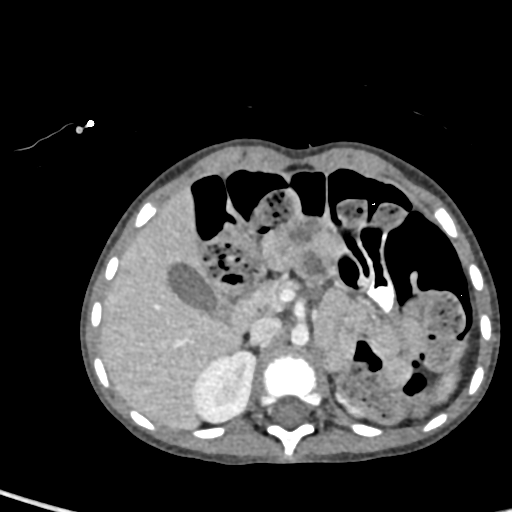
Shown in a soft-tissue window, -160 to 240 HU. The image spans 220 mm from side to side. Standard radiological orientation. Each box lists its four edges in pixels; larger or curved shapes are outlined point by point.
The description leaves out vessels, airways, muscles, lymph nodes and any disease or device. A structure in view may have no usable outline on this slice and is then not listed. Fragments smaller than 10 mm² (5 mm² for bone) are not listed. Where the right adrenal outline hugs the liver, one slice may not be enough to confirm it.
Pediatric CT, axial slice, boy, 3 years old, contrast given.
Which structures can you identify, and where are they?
| Label | Position |
|---|---|
| Vertebral canal | left=272, top=400, right=306, bottom=428 |
| Liver | outline (183, 190) (189, 197) (191, 232) (199, 265) (179, 258) (169, 261) (163, 269) (163, 284) (177, 303) (225, 324) (241, 338) (237, 350) (214, 356) (193, 376) (189, 399) (198, 425) (191, 430) (160, 425) (132, 407) (112, 385) (100, 350) (104, 302) (124, 254) (160, 209) |
| Gallbladder | outline (175, 261) (184, 261) (195, 267) (209, 282) (217, 295) (227, 304) (230, 309) (229, 313) (205, 313) (191, 309) (180, 302) (172, 294) (165, 280) (166, 268) |
| Spleen | outline (456, 365) (460, 367) (461, 376) (448, 400) (442, 404) (433, 405) (430, 408) (429, 413) (424, 417) (411, 417) (414, 408) (432, 391) (444, 373) |
| Pancreas | left=269, top=281, right=300, bottom=312 |
| Duodenum | outline (259, 289) (265, 291) (267, 294) (267, 307) (260, 315) (251, 321) (247, 330) (241, 333) (233, 327) (230, 321) (230, 316) (240, 301) (247, 301) (250, 296) |
| Small bowel | outline (417, 207) (429, 214) (448, 234) (463, 260) (474, 308) (470, 333) (462, 341) (455, 338) (465, 322) (458, 299) (446, 291) (429, 292) (419, 301) (421, 340) (408, 360) (409, 372) (401, 384) (393, 383) (379, 371) (368, 371) (361, 362) (346, 367) (334, 366) (321, 353) (314, 339) (317, 313) (334, 279) (326, 277) (306, 281) (292, 269) (285, 273) (268, 269) (261, 258) (265, 236) (276, 225) (296, 217) (319, 220) (333, 228) (349, 225) (392, 227) |
| Large bowel | outline (337, 166) (387, 180) (410, 194) (415, 205) (392, 225) (349, 223) (335, 226) (305, 215) (280, 221) (261, 240) (259, 272) (254, 287) (235, 302) (228, 301) (202, 267) (193, 231) (190, 183) (198, 176) (225, 174) (237, 168) (253, 167) (285, 173) (291, 170) (329, 171); outline (432, 293) (448, 293) (458, 302) (463, 321) (453, 339) (459, 344) (466, 342) (463, 355) (440, 373) (428, 393) (401, 422) (395, 425) (376, 423) (336, 387) (336, 381) (352, 366) (362, 364) (368, 373) (377, 373) (390, 384) (400, 387) (409, 376) (411, 360) (422, 343) (421, 303) |
| Left adrenal | left=323, top=358, right=339, bottom=372 |
| Right kidney | outline (239, 351) (248, 351) (255, 357) (245, 408) (237, 416) (222, 423) (216, 424) (202, 419) (196, 413) (192, 402) (192, 387) (196, 377) (215, 358) (224, 355) (231, 356) |
| Left kidney | left=334, top=392, right=365, bottom=419 |
| Bone | left=91, top=302, right=101, bottom=325; left=94, top=359, right=108, bottom=386; left=105, top=257, right=118, bottom=279; left=131, top=411, right=153, bottom=429; left=136, top=203, right=155, bottom=226; left=194, top=428, right=223, bottom=438; left=264, top=356, right=319, bottom=404; outline (304, 424) (312, 426) (313, 430) (310, 433) (303, 435) (298, 440) (290, 454) (287, 454) (285, 452) (285, 447) (282, 440) (268, 431) (268, 428) (270, 426) (275, 425) (279, 426) (288, 432) (292, 432); left=352, top=424, right=380, bottom=436; left=424, top=414, right=446, bottom=430; left=435, top=208, right=456, bottom=236; left=469, top=265, right=482, bottom=289; left=469, top=368, right=483, bottom=393; left=480, top=316, right=490, bottom=339 |
| Body surface (skin) | outline (246, 138) (298, 148) (339, 141) (380, 148) (431, 178) (462, 214) (483, 254) (495, 287) (499, 350) (491, 380) (479, 402) (460, 424) (439, 440) (402, 455) (351, 463) (214, 463) (174, 455) (146, 443) (121, 424) (96, 394) (82, 356) (80, 318) (90, 277) (113, 229) (136, 197) (170, 166) (208, 146) |